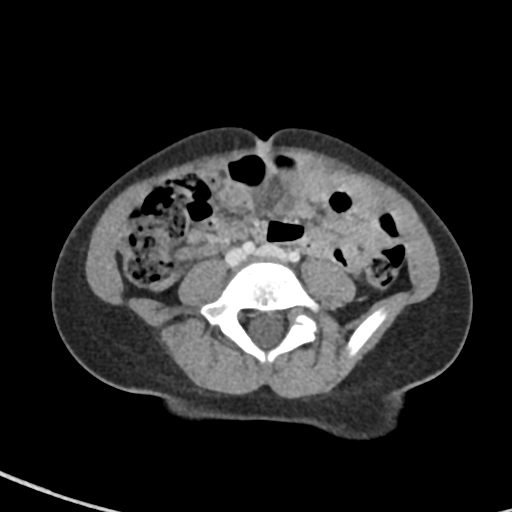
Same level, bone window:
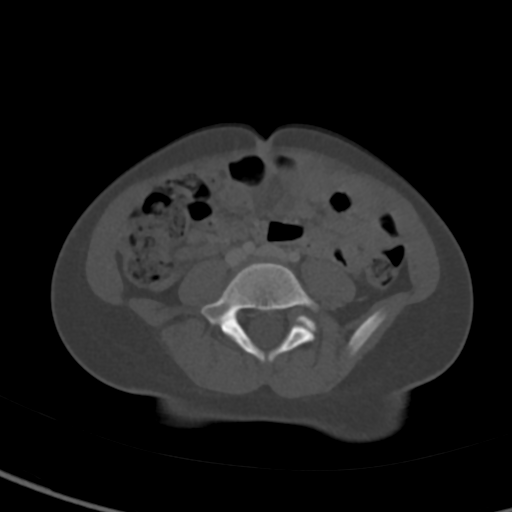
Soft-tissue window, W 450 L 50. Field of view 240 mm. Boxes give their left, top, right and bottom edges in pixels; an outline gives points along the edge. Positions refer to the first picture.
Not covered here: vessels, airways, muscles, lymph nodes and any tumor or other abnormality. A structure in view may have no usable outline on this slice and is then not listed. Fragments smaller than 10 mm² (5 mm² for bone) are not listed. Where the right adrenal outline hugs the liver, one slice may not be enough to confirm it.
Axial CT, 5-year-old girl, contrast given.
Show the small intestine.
Outline (258, 150) (310, 156) (357, 176) (372, 187) (395, 215) (403, 238) (374, 251) (358, 274) (326, 259) (305, 255) (292, 245) (259, 244) (250, 239) (211, 257) (178, 261) (176, 248) (197, 225) (211, 220) (218, 211) (213, 185) (198, 168) (218, 158).
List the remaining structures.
Large intestine: outline (184, 172) (196, 172) (207, 180) (213, 193) (215, 213) (197, 223) (174, 247) (173, 267) (163, 280) (140, 287) (124, 273) (115, 244) (118, 228) (127, 211) (142, 195) (168, 176); left=365, top=242, right=405, bottom=290
Bones: outline (253, 263) (269, 263) (286, 268) (309, 292) (316, 304) (315, 309) (295, 305) (270, 310) (243, 307) (237, 312) (238, 323) (266, 358) (298, 322) (298, 316) (304, 315) (313, 321) (315, 330) (311, 341) (280, 353) (271, 361) (267, 358) (261, 361) (245, 351) (217, 323) (212, 324) (201, 312) (205, 305) (215, 302) (222, 295) (242, 269); outline (378, 310) (381, 310) (385, 314) (385, 317) (358, 350) (354, 354) (350, 354) (348, 344) (354, 332) (369, 316)
Skin surface: outline (221, 125) (242, 126) (260, 133) (289, 126) (308, 126) (338, 135) (377, 158) (405, 180) (434, 210) (457, 243) (467, 266) (472, 294) (471, 319) (465, 341) (454, 360) (416, 389) (384, 430) (367, 436) (346, 436) (284, 422) (185, 419) (150, 399) (100, 380) (75, 359) (62, 340) (52, 310) (52, 280) (62, 247) (76, 222) (111, 183) (133, 166) (188, 134)